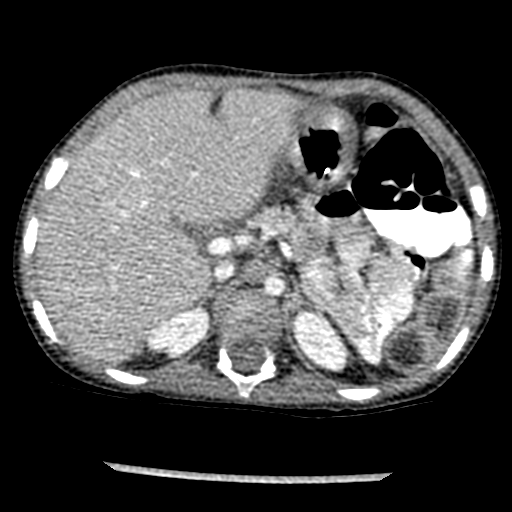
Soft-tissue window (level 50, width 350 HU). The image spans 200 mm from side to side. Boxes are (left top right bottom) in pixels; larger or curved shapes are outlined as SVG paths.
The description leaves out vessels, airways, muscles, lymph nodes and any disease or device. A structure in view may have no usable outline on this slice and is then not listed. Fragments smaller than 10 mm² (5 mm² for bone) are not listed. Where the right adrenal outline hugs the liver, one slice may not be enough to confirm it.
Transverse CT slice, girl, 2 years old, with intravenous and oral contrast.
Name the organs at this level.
Liver, right kidney, right adrenal gland, spinal canal, pancreas, left adrenal gland, stomach, left kidney, small intestine and large intestine.
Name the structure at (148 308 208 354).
Right kidney.
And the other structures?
- Liver: outline M243 87H283L307 97V103L272 166L263 197L251 211L226 221L199 222L169 217L164 225L182 230L209 267L210 278L203 295L193 304L154 323L128 356L107 362L84 356L58 331L38 293L34 249L48 198L90 138L137 102L163 92L202 89L212 93L211 101L215 106L225 93Z; 67.4 cm²
- Right adrenal gland: outline M218 280L217 304L214 321V308L212 299L209 298L202 304H199Z
- Spinal canal: (228 337 267 368)
- Pancreas: (246 206 298 235); 1.7 cm²
- Left adrenal gland: (287 292 311 313)
- Stomach: outline M325 107L338 108L347 116L353 128L354 146L345 169L331 183L318 189L312 188L301 175L294 157L292 142L294 132L303 118L312 110Z; 6.0 cm²
- Left kidney: (294 309 346 371); 3.4 cm²
- Small intestine: outline M406 126L415 128L423 136L447 168L448 185L460 198L473 230L472 265L465 275L425 279L415 309L388 331L382 342L381 358L373 363L356 350L337 322L304 293L298 263L302 229L299 200L304 192L328 193L334 190L352 171L363 148L371 146L389 131Z; 39.1 cm²
- Large intestine: (361 99 405 141); outline M449 280L457 282V288L466 298L461 319L451 340L441 354L424 367L410 373L394 371L383 353L387 338L394 330L415 318L422 299L429 291Z; 8.7 cm²
- Bones: (24 218 38 256); (33 301 56 340); (45 158 68 188); (107 369 145 383); outline M221 350L225 351L231 362L230 369L236 374L244 377L257 375L261 371L262 365L270 356L272 357V363L275 368L274 371L276 373L274 376L262 379L256 383L252 387L247 397L240 396L235 382L218 367Z; (339 388 377 400); outline M464 328H467L468 333L461 347L446 364L440 368H436V366L447 352L450 345Z; (470 186 486 215); (481 247 493 280)
- Skin surface: outline M188 62L287 73L361 70L381 74L422 94L463 137L477 157L495 198L503 246L501 277L495 304L483 332L465 360L440 387L410 403L379 411L260 409L116 393L69 376L48 358L24 318L12 275L14 232L26 191L54 145L111 90L147 70Z